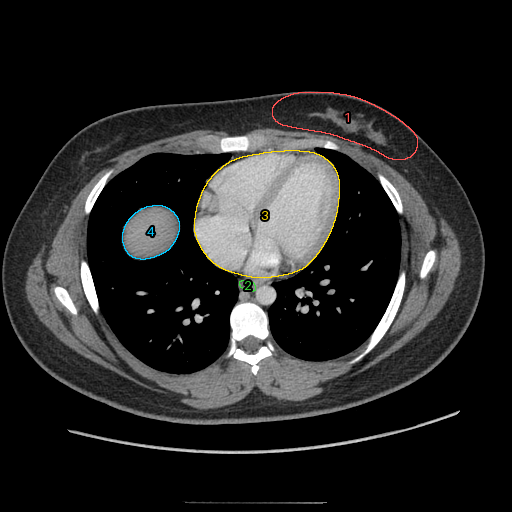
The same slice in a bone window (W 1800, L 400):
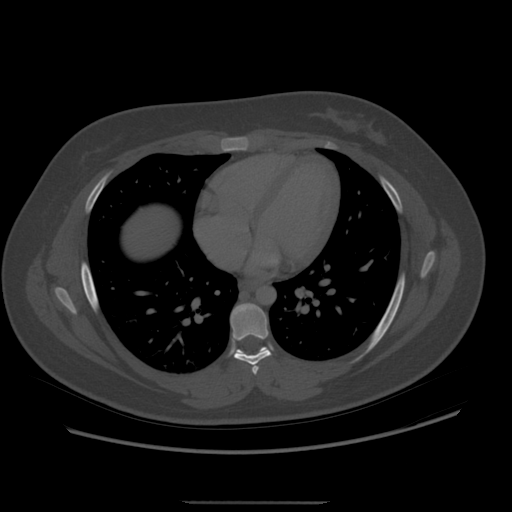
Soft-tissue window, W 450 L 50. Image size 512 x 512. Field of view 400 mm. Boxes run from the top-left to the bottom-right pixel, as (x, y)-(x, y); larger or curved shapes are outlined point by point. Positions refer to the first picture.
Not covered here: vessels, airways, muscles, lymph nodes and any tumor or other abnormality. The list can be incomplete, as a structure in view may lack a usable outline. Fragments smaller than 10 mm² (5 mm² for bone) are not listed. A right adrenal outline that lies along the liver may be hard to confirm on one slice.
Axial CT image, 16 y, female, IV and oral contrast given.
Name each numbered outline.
1: left breast
2: esophagus
3: heart
4: liver
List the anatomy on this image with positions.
[{"structure": "spinal canal", "location": ["outline (249, 336) (255, 337) (259, 342) (259, 347) (252, 351) (244, 349) (242, 345) (243, 340)"]},
{"structure": "right lung", "location": ["outline (151, 154) (227, 154) (229, 157) (205, 179) (195, 202) (191, 231) (205, 257) (237, 281) (237, 298) (229, 312) (229, 338) (221, 354) (204, 367) (186, 373) (157, 369) (124, 345) (100, 308) (88, 261) (88, 222) (99, 195) (112, 179) with a hole (148, 203) (165, 203) (173, 207) (182, 219) (182, 233) (175, 246) (163, 256) (149, 262) (133, 262) (121, 251) (119, 230) (140, 205) with a hole (138, 289) (149, 294) (137, 296) (134, 292) with a hole (195, 297) (200, 298) (201, 305) (193, 312) (189, 304) with a hole (179, 305) (184, 308) (175, 312) (173, 310) with a hole (149, 307) (155, 310) (152, 314) (145, 312) with a hole (194, 313) (201, 315) (208, 313) (209, 315) (200, 324) (196, 324) (193, 321) with a hole (185, 317) (192, 321) (188, 326) (181, 324) with a hole (177, 333) (182, 336) (184, 344) (177, 340) (167, 351) (166, 346)"], "area": "123.7 cm²"},
{"structure": "left lung", "location": ["outline (323, 148) (344, 154) (378, 182) (397, 214) (401, 242) (395, 285) (373, 330) (350, 351) (330, 359) (314, 360) (297, 357) (279, 345) (270, 328) (268, 311) (278, 296) (274, 283) (292, 278) (307, 268) (325, 246) (336, 222) (340, 207) (340, 176) (334, 163) (319, 151) with a hole (371, 259) (371, 265) (361, 272) (360, 267) with a hole (326, 263) (330, 265) (327, 272) (323, 269) with a hole (324, 277) (331, 281) (327, 286) (320, 286) (318, 282) with a hole (302, 285) (314, 293) (320, 304) (311, 305) (306, 314) (298, 315) (294, 310) (298, 299) (293, 291) with a hole (330, 287) (336, 290) (331, 296) (325, 293)"], "area": "90.6 cm²"},
{"structure": "heart", "location": ["outline (284, 150) (319, 154) (337, 172) (338, 206) (326, 241) (305, 267) (288, 274) (251, 277) (219, 267) (203, 252) (194, 232) (196, 206) (204, 186) (218, 169) (231, 160)"], "area": "91.9 cm²"},
{"structure": "esophagus", "location": ["(239, 280)-(255, 291)"]},
{"structure": "right breast", "location": ["outline (162, 105) (188, 108) (193, 115) (192, 124) (183, 131) (138, 144) (113, 155) (69, 189) (59, 190) (50, 183) (48, 171) (54, 158) (82, 129) (113, 114)"], "area": "33.6 cm²"},
{"structure": "left breast", "location": ["outline (298, 92) (346, 94) (374, 104) (398, 118) (414, 132) (417, 137) (415, 152) (405, 159) (392, 159) (336, 135) (282, 125) (275, 121) (272, 116) (273, 105) (281, 98)"], "area": "34.8 cm²"},
{"structure": "liver", "location": ["outline (152, 205) (162, 205) (174, 212) (179, 221) (177, 237) (170, 248) (159, 255) (145, 259) (132, 257) (125, 250) (122, 242) (124, 226) (135, 212)"], "area": "15.0 cm²"},
{"structure": "bones", "location": ["outline (57, 287) (63, 288) (66, 291) (76, 310) (75, 313) (71, 312) (59, 300) (55, 292) (55, 289)", "outline (83, 263) (87, 266) (93, 282) (93, 287) (97, 298) (97, 305) (95, 309) (93, 309) (86, 297) (82, 285) (81, 267)", "outline (108, 173) (110, 173) (106, 178) (103, 187) (91, 208) (87, 212) (85, 206) (86, 200) (90, 192) (94, 186)", "outline (237, 137) (245, 137) (247, 139) (248, 145) (245, 149) (235, 149) (226, 151) (222, 149) (221, 141) (223, 139)", "outline (244, 303) (254, 304) (261, 309) (267, 321) (266, 328) (268, 333) (263, 339) (251, 334) (240, 340) (236, 339) (234, 341) (235, 348) (240, 349) (248, 355) (256, 354) (264, 346) (269, 349) (269, 344) (273, 348) (270, 350) (270, 355) (262, 358) (256, 364) (258, 369) (255, 373) (252, 372) (252, 366) (249, 363) (239, 360) (235, 358) (233, 354) (230, 354) (233, 344) (233, 330) (231, 325) (232, 311) (236, 306)", "(325, 142)-(335, 147)", "outline (402, 275) (404, 277) (403, 292) (395, 315) (384, 334) (377, 343) (367, 351) (368, 346) (372, 341) (374, 332) (386, 312) (398, 281)", "outline (380, 176) (388, 181) (398, 193) (401, 202) (401, 211) (399, 211) (396, 208) (386, 192) (380, 180)", "outline (430, 251) (434, 253) (434, 260) (426, 274) (422, 277) (422, 266) (426, 255)"]},
{"structure": "skin surface", "location": ["outline (288, 92) (344, 94) (383, 108) (414, 131) (459, 182) (479, 224) (485, 261) (477, 306) (451, 351) (420, 378) (361, 405) (313, 417) (235, 425) (192, 425) (142, 417) (88, 397) (45, 371) (24, 348) (10, 321) (1, 292) (1, 256) (18, 215) (60, 149) (88, 125) (119, 112) (146, 106) (217, 102)"]}]